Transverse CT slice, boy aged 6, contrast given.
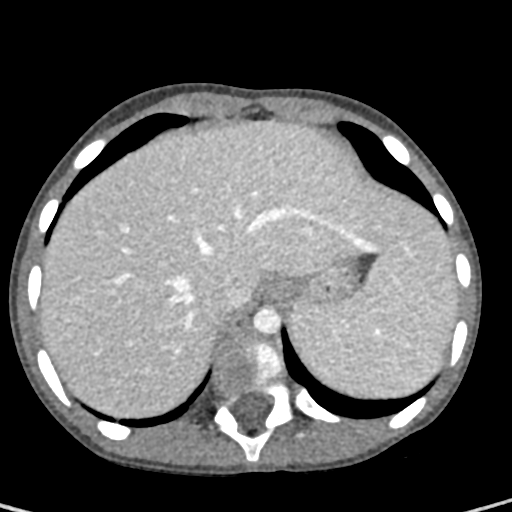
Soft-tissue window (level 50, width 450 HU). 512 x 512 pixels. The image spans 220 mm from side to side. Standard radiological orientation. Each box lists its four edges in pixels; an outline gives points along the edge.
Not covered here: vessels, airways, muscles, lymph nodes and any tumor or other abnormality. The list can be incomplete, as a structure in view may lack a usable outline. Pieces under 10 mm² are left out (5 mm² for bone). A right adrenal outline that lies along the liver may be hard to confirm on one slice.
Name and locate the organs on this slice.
- Liver: outline (248, 122) (291, 124) (320, 134) (344, 153) (368, 183) (415, 204) (435, 220) (447, 241) (457, 284) (457, 309) (447, 345) (440, 303) (426, 273) (410, 258) (396, 251) (355, 252) (337, 257) (306, 275) (270, 273) (251, 288) (235, 286) (224, 292) (220, 298) (217, 332) (203, 372) (193, 389) (169, 409) (126, 417) (86, 403) (72, 391) (58, 371) (48, 351) (42, 327) (41, 299) (46, 261) (63, 214) (94, 179) (148, 144) (187, 132)
- Right lung: outline (155, 114) (182, 116) (186, 121) (181, 125) (170, 125) (158, 131) (134, 149) (126, 151) (120, 157) (91, 176) (69, 198) (66, 198) (68, 189) (78, 175) (114, 139) (137, 122); outline (186, 403) (186, 409) (183, 412) (166, 421) (161, 421) (150, 425) (130, 424) (128, 422) (134, 420) (149, 420) (151, 418) (159, 418) (161, 416) (165, 416) (173, 412) (177, 408)
- Spinal canal: left=233, top=395, right=269, bottom=425
- Esophagus: left=263, top=278, right=294, bottom=296
- Left lung: outline (285, 335) (297, 359) (309, 375) (316, 382) (340, 396) (363, 402) (379, 402) (381, 400) (386, 402) (389, 400) (402, 400) (415, 397) (404, 407) (386, 415) (351, 417) (349, 415) (335, 413) (321, 405) (310, 394) (308, 389) (290, 374) (284, 355); outline (342, 122) (360, 126) (370, 132) (393, 159) (404, 166) (421, 183) (429, 195) (434, 209) (429, 209) (411, 195) (377, 179) (368, 170) (351, 141) (339, 129) (339, 124)
- Spleen: outline (385, 253) (403, 256) (428, 280) (443, 322) (441, 359) (433, 376) (409, 393) (388, 397) (348, 393) (325, 381) (303, 357) (292, 336) (290, 313) (299, 300) (329, 303) (350, 295) (363, 282) (374, 262)
- Stomach: left=300, top=259, right=358, bottom=301
- Bones: left=28, top=266, right=41, bottom=308; outline (41, 350) (43, 350) (50, 359) (65, 396) (70, 403) (69, 405) (66, 405) (55, 394) (41, 372) (38, 365) (38, 353); left=39, top=199, right=57, bottom=231; left=74, top=140, right=104, bottom=168; left=98, top=421, right=129, bottom=440; outline (280, 384) (287, 391) (291, 417) (287, 421) (276, 425) (271, 430) (259, 450) (257, 459) (254, 461) (249, 460) (247, 459) (242, 446) (220, 428) (220, 425) (215, 420) (216, 414) (218, 410) (224, 406) (235, 420) (237, 424) (236, 430) (248, 438) (255, 438) (269, 429) (265, 422) (274, 406) (274, 396) (265, 389) (270, 386); outline (260, 344) (264, 344) (272, 349) (279, 360) (280, 369) (274, 375) (270, 375) (264, 378) (259, 383) (261, 379) (260, 375) (262, 371) (265, 369) (264, 367) (259, 367) (257, 359) (258, 354) (255, 347); outline (302, 389) (304, 389) (320, 407) (337, 417) (339, 419) (338, 421) (329, 422) (322, 419) (317, 419) (305, 413) (296, 404) (296, 397); left=383, top=136, right=409, bottom=164; left=390, top=398, right=425, bottom=428; left=434, top=194, right=453, bottom=224; left=451, top=321, right=467, bottom=365; left=456, top=254, right=470, bottom=286
- Skin surface: outline (196, 82) (246, 88) (322, 90) (372, 108) (415, 143) (448, 187) (467, 222) (481, 274) (479, 326) (467, 368) (451, 398) (429, 423) (362, 463) (320, 473) (227, 477) (180, 475) (118, 465) (94, 454) (55, 419) (36, 394) (23, 369) (10, 324) (9, 280) (20, 232) (44, 183) (81, 136) (114, 107) (155, 88)